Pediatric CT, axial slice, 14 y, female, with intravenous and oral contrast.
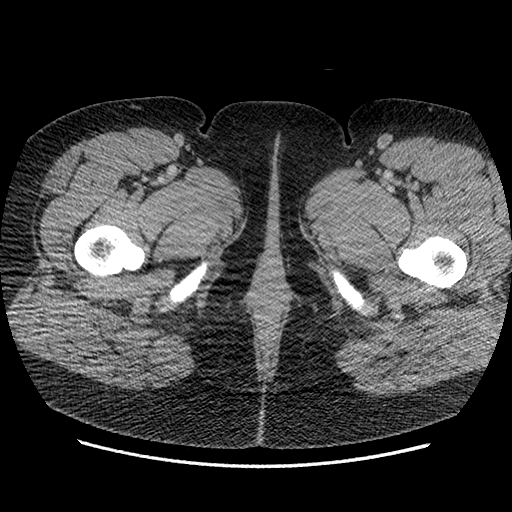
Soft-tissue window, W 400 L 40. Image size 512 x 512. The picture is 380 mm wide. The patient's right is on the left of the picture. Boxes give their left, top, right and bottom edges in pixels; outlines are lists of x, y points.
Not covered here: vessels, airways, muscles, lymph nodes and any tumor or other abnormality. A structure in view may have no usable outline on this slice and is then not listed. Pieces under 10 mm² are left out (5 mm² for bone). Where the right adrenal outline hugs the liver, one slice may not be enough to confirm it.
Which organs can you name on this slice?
Upper right femur and upper left femur.
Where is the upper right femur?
Outline (102, 225) (119, 226) (127, 237) (142, 250) (144, 258) (137, 269) (118, 271) (111, 275) (100, 275) (88, 271) (78, 262) (74, 255) (75, 243) (85, 232).
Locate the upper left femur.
Outline (432, 237) (449, 240) (458, 246) (465, 256) (465, 269) (462, 276) (457, 282) (444, 288) (439, 288) (402, 271) (398, 264) (403, 250) (416, 248).
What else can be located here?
- Remaining bones: outline (203, 264) (205, 265) (205, 272) (199, 280) (197, 287) (182, 300) (174, 301) (171, 299) (170, 293) (173, 288); outline (335, 273) (339, 273) (361, 296) (362, 303) (359, 308) (354, 307) (340, 293) (334, 279)
- Body surface (skin): outline (152, 96) (182, 98) (209, 115) (236, 102) (296, 102) (316, 108) (340, 122) (368, 102) (401, 98) (455, 108) (471, 119) (497, 172) (510, 217) (510, 294) (489, 359) (472, 391) (452, 416) (395, 437) (327, 449) (252, 447) (226, 450) (180, 447) (109, 433) (67, 417) (48, 404) (20, 354) (1, 293) (1, 218) (14, 173) (30, 138) (55, 119) (100, 102)